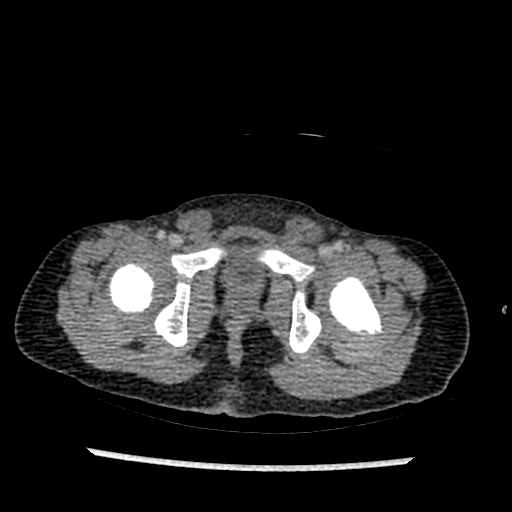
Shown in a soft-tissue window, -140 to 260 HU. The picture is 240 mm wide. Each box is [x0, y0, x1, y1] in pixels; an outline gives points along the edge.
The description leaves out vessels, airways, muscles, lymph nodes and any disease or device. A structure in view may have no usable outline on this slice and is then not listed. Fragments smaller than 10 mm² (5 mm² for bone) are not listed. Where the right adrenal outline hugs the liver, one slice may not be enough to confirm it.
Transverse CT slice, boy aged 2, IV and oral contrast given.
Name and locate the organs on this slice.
Bladder: outline 234,257 253,259 261,263 265,267 265,280 262,287 257,289 230,289 225,287 221,283 221,269 227,260; area 2.9 cm²
Rectum: outline 229,314 250,316 251,320 241,335 231,337 224,327 223,322; area 1.1 cm²
Prostate gland: outline 243,291 259,291 261,293 257,308 252,312 233,312 226,310 223,306 224,295 227,292; area 1.6 cm²
Upper right femur: outline 131,263 145,270 151,277 154,285 150,303 147,307 138,312 127,312 120,309 114,304 110,295 110,282 114,273 119,267; area 3.8 cm²
Upper left femur: outline 350,276 356,278 361,283 375,308 379,324 379,329 377,331 362,332 348,329 330,310 329,299 332,289 342,279; area 4.4 cm²
Remaining bones: outline 178,283 183,283 189,286 189,301 186,318 187,340 181,346 175,346 167,341 161,334 156,331 154,325 154,322 159,313 174,300 176,296 176,286; outline 210,248 217,248 221,252 215,263 206,269 199,269 191,277 188,277 184,273 179,273 172,264 172,256 187,255; outline 267,250 278,250 294,260 312,267 313,270 307,273 300,281 298,281 289,273 280,273 274,271 261,259 261,257; outline 298,292 303,294 305,307 317,316 321,325 319,333 310,346 303,352 294,351 289,344 289,334 292,326 292,303
Body surface (skin): outline 224,193 287,198 360,230 410,238 434,251 451,272 461,292 469,322 465,355 447,386 427,400 351,418 271,416 238,419 167,409 98,391 37,364 23,352 15,333 20,299 38,265 63,238 93,224 150,216 195,198